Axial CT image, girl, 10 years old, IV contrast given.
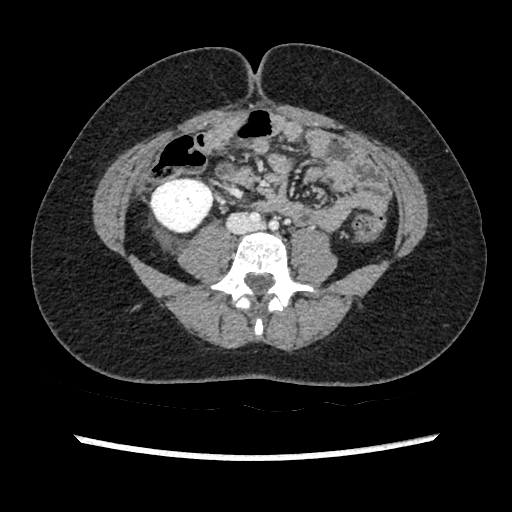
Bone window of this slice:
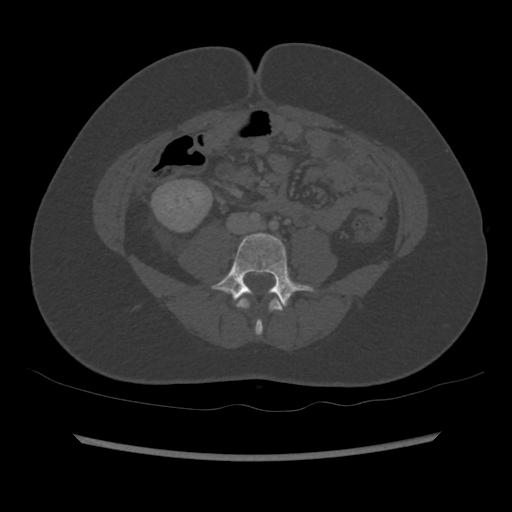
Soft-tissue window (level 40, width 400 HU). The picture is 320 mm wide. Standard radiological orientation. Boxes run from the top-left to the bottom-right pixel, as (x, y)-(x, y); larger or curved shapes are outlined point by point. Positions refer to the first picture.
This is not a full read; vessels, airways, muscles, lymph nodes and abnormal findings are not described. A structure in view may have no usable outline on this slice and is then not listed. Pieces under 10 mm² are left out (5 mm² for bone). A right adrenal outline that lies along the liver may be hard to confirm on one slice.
Anatomy:
Large intestine: (146, 133)-(208, 183); (352, 213)-(386, 243)
Right kidney: outline (181, 178) (196, 178) (203, 181) (210, 188) (213, 198) (209, 212) (188, 233) (178, 233) (166, 228) (155, 217) (150, 206) (151, 195) (156, 187) (165, 182)
Small intestine: outline (251, 107) (273, 110) (298, 124) (338, 133) (354, 142) (375, 162) (389, 183) (393, 195) (387, 202) (387, 213) (382, 216) (355, 208) (334, 231) (327, 232) (315, 225) (296, 225) (278, 212) (257, 211) (252, 205) (259, 198) (243, 186) (219, 180) (215, 167) (222, 160) (239, 166) (248, 165) (260, 174) (267, 174) (271, 170) (264, 158) (242, 146) (231, 147) (214, 157) (198, 148) (194, 137) (196, 132) (207, 130) (224, 114)
Bones: outline (259, 232) (272, 235) (281, 241) (285, 248) (289, 278) (293, 282) (307, 285) (313, 290) (294, 291) (281, 310) (270, 310) (268, 307) (269, 303) (277, 297) (274, 293) (268, 292) (275, 283) (273, 275) (269, 272) (249, 271) (245, 274) (243, 280) (251, 293) (244, 293) (240, 297) (248, 301) (247, 307) (238, 307) (236, 305) (238, 300) (235, 300) (230, 293) (212, 288) (231, 269) (238, 246) (243, 238); (255, 319)-(262, 334)
Skin surface: outline (289, 43) (324, 46) (363, 62) (408, 96) (450, 148) (477, 201) (486, 247) (483, 288) (469, 321) (456, 339) (421, 369) (393, 381) (359, 387) (304, 385) (269, 379) (137, 383) (114, 379) (87, 367) (64, 348) (48, 327) (34, 296) (30, 271) (30, 245) (36, 215) (68, 150) (93, 114) (125, 82) (158, 60) (185, 50) (214, 46) (234, 50) (256, 61) (272, 48)